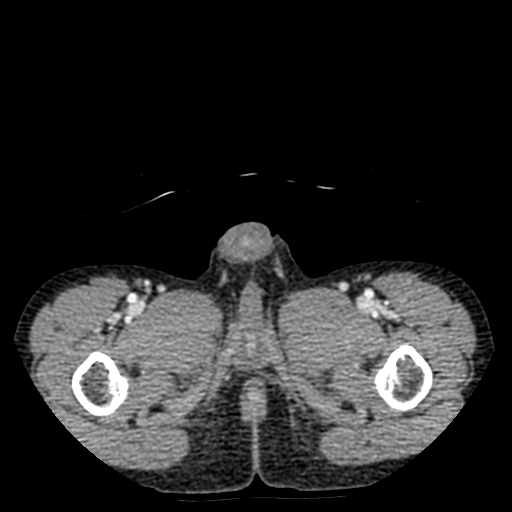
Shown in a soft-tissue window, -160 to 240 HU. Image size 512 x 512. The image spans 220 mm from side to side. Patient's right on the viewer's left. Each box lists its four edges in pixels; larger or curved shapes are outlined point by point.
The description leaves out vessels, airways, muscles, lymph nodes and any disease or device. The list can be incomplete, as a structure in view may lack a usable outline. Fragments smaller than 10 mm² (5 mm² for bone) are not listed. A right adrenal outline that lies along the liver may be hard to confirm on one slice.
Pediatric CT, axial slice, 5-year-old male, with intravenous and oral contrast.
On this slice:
| Organ or tissue | Where |
|---|---|
| Right proximal femur | outline (95, 351) (111, 359) (128, 385) (123, 401) (111, 413) (106, 415) (92, 414) (76, 397) (72, 386) (76, 371) |
| Left proximal femur | outline (405, 345) (410, 346) (427, 363) (431, 370) (432, 378) (429, 389) (415, 406) (399, 409) (392, 407) (382, 397) (376, 387) (375, 377) (383, 368) (390, 355) |
| Skin surface | outline (245, 223) (258, 224) (272, 231) (297, 261) (312, 272) (328, 272) (371, 261) (423, 262) (452, 272) (478, 298) (491, 333) (491, 350) (479, 379) (447, 425) (414, 456) (379, 479) (354, 488) (319, 492) (261, 485) (218, 494) (161, 491) (128, 477) (86, 447) (59, 419) (34, 383) (18, 347) (17, 327) (27, 302) (45, 282) (73, 268) (104, 264) (144, 266) (190, 275) (206, 263) (226, 232) |